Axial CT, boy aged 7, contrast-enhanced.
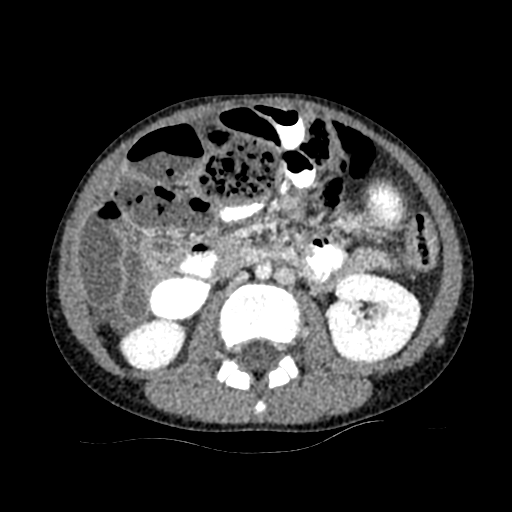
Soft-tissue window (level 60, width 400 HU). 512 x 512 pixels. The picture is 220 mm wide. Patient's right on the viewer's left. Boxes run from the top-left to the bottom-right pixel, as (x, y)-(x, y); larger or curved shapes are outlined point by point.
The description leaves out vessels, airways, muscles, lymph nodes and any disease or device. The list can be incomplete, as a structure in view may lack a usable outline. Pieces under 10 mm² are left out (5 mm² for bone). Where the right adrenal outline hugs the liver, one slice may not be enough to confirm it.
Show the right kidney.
Outline (155, 319) (170, 320) (180, 324) (184, 330) (183, 344) (175, 358) (164, 367) (156, 369) (134, 367) (122, 355) (120, 341) (132, 328) (143, 322).
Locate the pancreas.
At (215, 235)-(242, 256); outline (358, 247) (367, 247) (392, 255) (399, 261) (402, 271) (398, 272) (383, 268) (363, 269) (343, 276) (332, 289) (327, 291) (319, 291) (317, 289) (318, 285) (323, 284) (329, 280) (349, 260) (354, 250).
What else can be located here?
Stomach: outline (374, 178) (385, 178) (394, 183) (399, 189) (403, 199) (406, 217) (402, 226) (395, 232) (387, 232) (376, 228) (371, 224) (366, 214) (364, 206) (364, 190) (367, 183)
Small intestine: outline (246, 104) (270, 104) (312, 112) (296, 149) (316, 171) (323, 172) (314, 191) (315, 206) (323, 212) (327, 223) (347, 205) (356, 206) (373, 229) (391, 235) (393, 240) (386, 249) (356, 245) (333, 274) (316, 283) (312, 289) (303, 283) (293, 265) (281, 259) (267, 258) (225, 283) (214, 283) (205, 304) (193, 316) (185, 320) (156, 317) (152, 312) (151, 288) (140, 235) (152, 228) (195, 232) (216, 230) (223, 224) (223, 208) (253, 203) (265, 205) (282, 181) (281, 153) (272, 141) (236, 130) (219, 147) (208, 142) (194, 123) (209, 112) with a hole (228, 233) (241, 237) (244, 245) (234, 254) (220, 258) (214, 251) (215, 240)
Large intestine: outline (188, 122) (208, 144) (218, 149) (222, 149) (235, 134) (246, 134) (273, 144) (279, 152) (281, 176) (267, 202) (258, 200) (222, 206) (218, 227) (194, 229) (162, 225) (143, 229) (138, 235) (138, 243) (147, 277) (150, 311) (145, 319) (120, 334) (96, 315) (82, 289) (76, 266) (80, 223) (115, 165) (140, 136) (162, 125); outline (317, 115) (333, 118) (362, 130) (373, 139) (376, 146) (375, 159) (361, 179) (355, 180) (349, 173) (339, 174) (346, 180) (346, 198) (343, 207) (330, 220) (327, 220) (326, 213) (316, 203) (316, 192) (324, 178) (338, 172) (318, 170) (299, 148) (306, 135) (309, 120); outline (421, 209) (429, 213) (436, 226) (439, 238) (439, 256) (437, 263) (431, 269) (422, 272) (413, 272) (404, 265) (401, 259) (401, 254) (405, 248) (406, 230) (413, 216)
Left kidney: outline (357, 273) (373, 274) (395, 282) (408, 290) (419, 305) (419, 321) (409, 340) (391, 355) (372, 362) (343, 356) (336, 349) (328, 327) (327, 311) (338, 299) (335, 294) (338, 284) (345, 277)
Bones: outline (226, 360) (234, 362) (240, 371) (245, 372) (250, 377) (249, 386) (247, 389) (232, 387) (227, 385) (224, 380) (220, 381) (217, 378) (218, 372) (224, 361); outline (247, 284) (271, 285) (291, 294) (297, 304) (299, 321) (298, 330) (289, 342) (274, 342) (264, 337) (253, 337) (230, 347) (226, 345) (220, 330) (222, 308) (230, 294); (256, 403)-(263, 410); outline (286, 356) (289, 356) (292, 359) (297, 369) (297, 374) (295, 377) (291, 377) (286, 383) (271, 388) (269, 386) (268, 375) (271, 371) (279, 366) (280, 361)
Skin surface: outline (278, 95) (322, 98) (362, 116) (402, 141) (435, 175) (460, 218) (471, 253) (473, 291) (463, 337) (445, 368) (422, 391) (389, 411) (350, 427) (309, 433) (197, 432) (169, 427) (126, 411) (92, 390) (74, 372) (52, 333) (46, 305) (46, 276) (54, 237) (66, 207) (99, 155) (123, 135) (160, 112) (200, 97) (253, 99)